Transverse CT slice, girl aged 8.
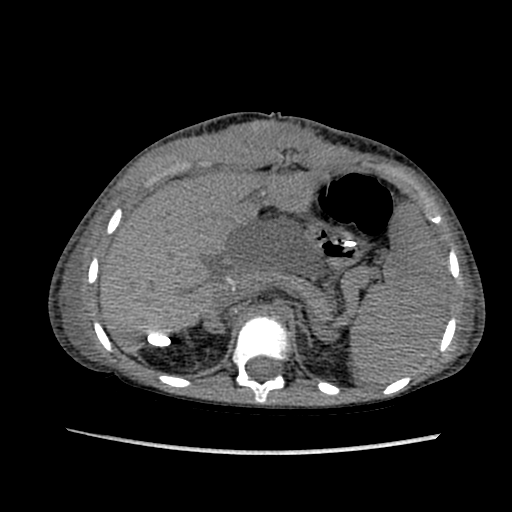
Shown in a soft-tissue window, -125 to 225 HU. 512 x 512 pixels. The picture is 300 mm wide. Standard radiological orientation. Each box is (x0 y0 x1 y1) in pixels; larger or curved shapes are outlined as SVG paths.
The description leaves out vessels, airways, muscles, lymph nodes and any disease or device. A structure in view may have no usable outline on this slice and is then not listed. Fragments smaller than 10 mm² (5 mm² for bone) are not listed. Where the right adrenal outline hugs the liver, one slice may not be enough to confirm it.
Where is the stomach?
At (307 225 366 266).
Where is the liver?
Outline M312 170L324 171L326 175L313 192L307 209L293 211L277 204L261 205L250 220L228 234L219 251L204 258L213 280V294L201 318L170 333H149L132 350H124L114 341L100 306L102 268L120 226L139 203L170 182L199 174Z.
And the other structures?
- Duodenum: outline M215 298H220L221 300L218 315L224 327L223 333L210 331L205 328L203 323L205 317L213 305Z
- Pancreas: outline M263 270H280L307 280L328 298L333 306L334 316L329 320L320 319L305 298L279 281L269 279L248 281L247 277L249 274Z
- Spinal canal: (248 356 278 380)
- Left adrenal gland: (296 320 313 348)
- Large intestine: outline M351 171L375 176L389 188L393 195V213L385 230L379 236L366 235L353 224H339L318 207L317 197L321 189L332 179Z
- Spleen: outline M404 200L422 212L443 246L452 282L449 318L433 351L415 370L385 385H356L351 378L350 327L368 289L375 282L384 281L382 270L390 253L388 233L396 209Z
- Bones: (88 259 97 282); (95 324 110 349); (108 210 120 232); (160 376 188 386); outline M256 318H266L278 324L283 331L284 338L282 340L285 343L279 351L280 357L259 353L248 358L243 365L247 378L260 385L267 381L274 380L279 376L281 377L283 381L282 386L280 388L270 389L266 393L263 401H259L256 398V392L251 387L242 385L237 380L239 366L235 360L237 359L235 356L240 332L248 322Z; (318 382 338 394); (384 378 408 393); (441 320 455 350); (450 253 458 276)
- Skin surface: outline M234 112L297 116L370 138L406 156L433 181L451 205L465 233L485 301L481 338L460 371L383 403L317 411H272L203 405L149 393L97 373L66 352L50 323L48 292L60 255L88 209L108 183L137 154L157 140L193 124Z